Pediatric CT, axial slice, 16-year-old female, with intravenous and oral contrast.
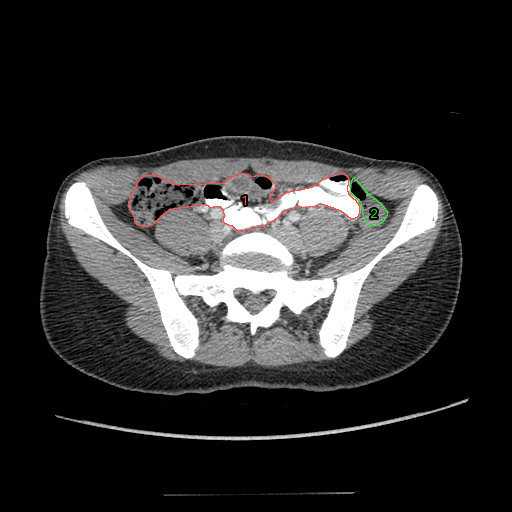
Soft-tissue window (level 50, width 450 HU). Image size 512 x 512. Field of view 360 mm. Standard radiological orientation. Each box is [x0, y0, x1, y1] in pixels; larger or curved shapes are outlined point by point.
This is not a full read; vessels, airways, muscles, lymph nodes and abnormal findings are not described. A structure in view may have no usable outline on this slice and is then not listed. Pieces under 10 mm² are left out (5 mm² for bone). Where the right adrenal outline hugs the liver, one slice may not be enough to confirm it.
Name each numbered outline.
1: small intestine
2: large intestine
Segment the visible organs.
- Small intestine: outline 342,172 348,177 348,193 359,205 359,214 353,219 337,209 318,204 288,209 265,225 238,231 223,222 224,214 219,206 197,204 170,209 153,224 143,226 135,223 128,207 137,181 145,175 157,175 175,184 222,183 239,173 265,175 275,183 269,197 274,201 285,192 310,187 327,176
- Large intestine: outline 352,178 357,180 372,197 382,204 387,211 387,215 381,223 377,225 370,225 364,220 361,203 350,192 350,183
- Bones: outline 77,182 86,185 112,236 142,263 167,270 173,281 179,275 215,275 229,264 260,272 283,269 296,281 331,278 335,287 337,275 362,268 391,241 418,186 425,185 431,189 438,201 438,209 433,227 396,246 374,264 361,285 345,347 337,355 331,357 325,353 319,333 328,316 333,292 299,313 282,302 277,317 267,326 258,326 254,333 248,321 239,322 227,317 228,307 223,301 211,306 200,295 179,294 198,328 194,354 186,358 171,345 149,280 135,261 68,222 65,196 with a hole 237,287 248,288 255,293 273,288 276,294 259,313 251,315 234,298 233,290; outline 253,232 260,232 270,235 283,244 291,254 291,264 287,266 282,263 279,258 257,251 247,251 238,254 234,253 232,255 222,253 223,249 231,241 244,234 249,234
- Skin surface: outline 219,136 258,136 310,142 368,158 410,162 434,176 457,224 461,242 461,278 451,319 425,355 400,373 349,389 309,391 235,387 208,393 158,395 108,385 74,368 53,350 42,326 40,289 52,207 63,181 94,160 135,156